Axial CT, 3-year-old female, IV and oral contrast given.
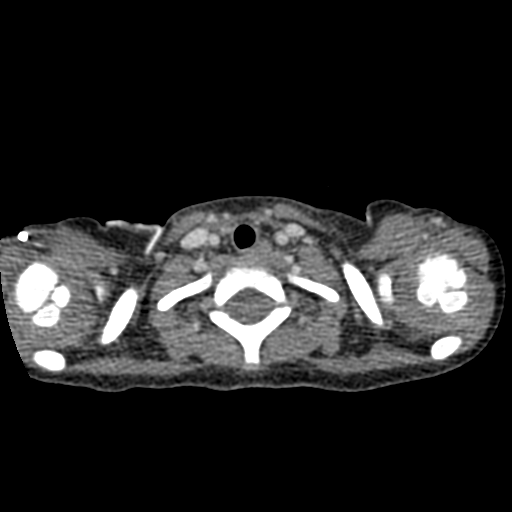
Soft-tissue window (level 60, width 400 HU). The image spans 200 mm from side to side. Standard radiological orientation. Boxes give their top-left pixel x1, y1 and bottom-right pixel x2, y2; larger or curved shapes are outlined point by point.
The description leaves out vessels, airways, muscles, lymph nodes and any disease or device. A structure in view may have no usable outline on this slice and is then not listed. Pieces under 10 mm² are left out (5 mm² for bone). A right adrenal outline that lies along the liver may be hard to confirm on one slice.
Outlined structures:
[{"structure": "vertebral canal", "location": ["x1=230 y1=293 x2=267 y2=321"]},
{"structure": "esophagus", "location": ["x1=253 y1=238 x2=273 y2=259"]},
{"structure": "bone", "location": ["x1=16 y1=263 x2=69 y2=326", "x1=34 y1=350 x2=64 y2=370", "outline [128, 291, 130, 291, 136, 297, 135, 305, 131, 313, 131, 316, 124, 328, 114, 339, 108, 342, 104, 342, 102, 339, 104, 329, 110, 318, 112, 310, 121, 296]", "outline [207, 274, 211, 275, 211, 281, 206, 288, 202, 289, 197, 293, 183, 297, 166, 310, 162, 311, 158, 309, 158, 303, 164, 296, 175, 289, 201, 279]", "outline [284, 307, 290, 309, 289, 314, 261, 340, 258, 348, 258, 361, 256, 363, 247, 362, 245, 360, 244, 347, 239, 340, 217, 325, 210, 316, 212, 312, 221, 311, 227, 314, 230, 319, 242, 325, 253, 325, 262, 321, 274, 309]", "outline [235, 268, 262, 270, 267, 275, 274, 277, 280, 283, 283, 291, 283, 300, 278, 301, 253, 286, 245, 286, 219, 305, 215, 300, 214, 295, 217, 285, 229, 272]", "x1=289 y1=276 x2=338 y2=302", "outline [347, 265, 356, 269, 362, 275, 367, 283, 379, 313, 381, 320, 380, 323, 373, 321, 361, 308, 354, 297, 345, 277, 344, 270]", "x1=379 y1=275 x2=391 y2=301", "x1=417 y1=255 x2=466 y2=312", "x1=431 y1=336 x2=460 y2=358"]},
{"structure": "body surface (skin)", "location": ["outline [230, 196, 279, 196, 343, 212, 356, 212, 387, 200, 437, 210, 479, 228, 495, 243, 510, 275, 510, 296, 491, 338, 466, 363, 433, 377, 365, 391, 302, 387, 171, 387, 98, 391, 44, 381, 26, 366, 1, 311, 1, 307, 5, 307, 0, 282, 1, 234, 66, 218, 154, 222, 193, 204]"]}]